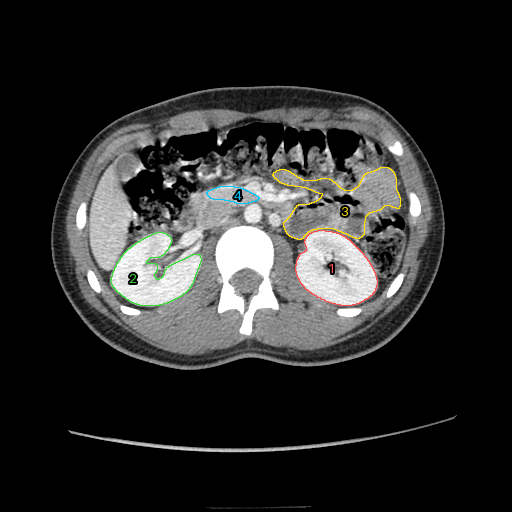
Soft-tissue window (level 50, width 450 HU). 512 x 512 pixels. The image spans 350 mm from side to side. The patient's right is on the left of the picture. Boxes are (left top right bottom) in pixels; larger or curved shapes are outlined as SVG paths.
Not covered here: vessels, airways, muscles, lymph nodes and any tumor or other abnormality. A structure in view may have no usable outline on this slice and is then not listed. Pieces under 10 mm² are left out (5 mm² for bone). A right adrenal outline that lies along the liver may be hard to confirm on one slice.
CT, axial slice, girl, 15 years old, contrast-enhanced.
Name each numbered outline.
1: left kidney
2: right kidney
3: small bowel
4: pancreas
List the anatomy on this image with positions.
| Structure | Location |
|---|---|
| Vertebral canal | (232 269 259 290) |
| Liver | outline M110 165L125 198L126 235L123 247L115 262L109 270H105L98 264L93 255L89 237V222L96 188Z |
| Gallbladder | (114 154 138 179) |
| Pancreas | (206 186 259 203) |
| Duodenum | outline M201 194L205 195L206 198L197 207L192 225L185 231H176L174 229L176 223L185 213L192 200L196 196Z; outline M264 201L276 203H290L292 204V208L287 216L282 218L277 211L266 207L262 203Z |
| Small bowel | outline M380 167H388L394 172L400 206L396 208L385 205L370 212L365 217L364 234L361 237L355 238L332 228L313 229L301 239L286 233L283 222L296 205L313 202L322 194L305 187L281 183L274 178L273 172L285 169L304 180L329 178L341 188L351 190L359 184L365 173Z |
| Large bowel | outline M249 121L355 130L380 143L384 159L364 172L349 188L329 176L304 178L284 166H277L264 175L237 176L221 164L212 163L197 172V190L171 227L133 239L128 236V201L123 184L139 171L137 151L142 146L174 134L229 128Z; (362 207 406 278) |
| Right kidney | outline M156 232L166 233L171 238V243L163 255L151 257L146 262L157 264L154 274L157 279L163 275L166 267L192 254H199L201 261L193 283L181 296L159 305H139L117 292L110 279L123 253L136 242Z |
| Left kidney | outline M317 230L332 231L345 236L364 254L377 279L372 295L356 304L340 305L325 301L304 288L296 275V260L306 249V236Z |
| Bone | (76 203 86 228); (87 270 100 292); (120 305 140 315); outline M236 226H251L261 230L269 237L273 246V262L268 277L278 308L257 309L248 335L239 331L243 320L242 313L237 309H229L221 313L218 311L223 282L216 263V246L223 234Z with a hole M244 267L255 270L263 277L258 293L251 299L245 313L243 299L234 293V288L228 283L230 277Z; (337 308 360 317); (386 274 403 297); (389 141 402 155); (410 193 420 216) |
| Body surface (skin) | outline M229 86H303L365 98L388 112L407 131L425 157L437 184L443 209L441 257L431 286L416 312L395 336L377 349L325 365H290L246 357L200 369L167 367L123 353L103 341L82 320L67 298L52 259V220L62 186L85 147L106 126L130 112L191 92Z |